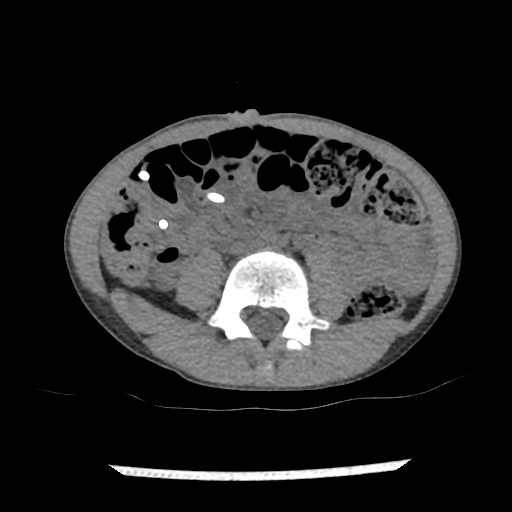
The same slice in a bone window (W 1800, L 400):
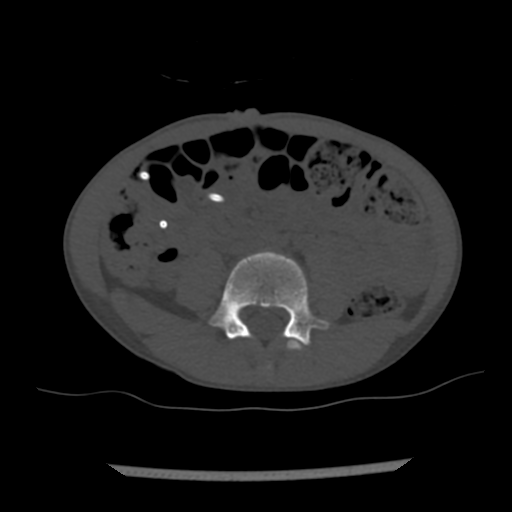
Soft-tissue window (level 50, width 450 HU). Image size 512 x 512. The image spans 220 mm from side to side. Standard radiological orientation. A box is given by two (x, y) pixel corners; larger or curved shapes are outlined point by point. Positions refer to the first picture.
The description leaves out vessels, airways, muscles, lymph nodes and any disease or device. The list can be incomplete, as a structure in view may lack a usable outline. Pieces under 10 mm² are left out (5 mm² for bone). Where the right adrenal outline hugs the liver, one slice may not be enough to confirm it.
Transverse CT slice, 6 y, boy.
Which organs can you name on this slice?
Large intestine and small intestine.
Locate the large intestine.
Outline (176, 142) (180, 144) (180, 150) (169, 163) (152, 161) (137, 172) (146, 185) (142, 194) (153, 226) (152, 270) (171, 287) (159, 292) (130, 286) (118, 280) (102, 260) (99, 245) (102, 219) (112, 196) (134, 164) (147, 153); outline (258, 123) (365, 148) (414, 187) (425, 211) (423, 225) (416, 229) (400, 229) (354, 208) (329, 207) (313, 192) (302, 164) (283, 152) (270, 152) (260, 144) (253, 129); (345, 279)-(405, 320).
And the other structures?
Small intestine: outline (237, 125) (249, 126) (258, 145) (269, 154) (281, 153) (299, 164) (313, 195) (328, 209) (353, 210) (399, 231) (430, 227) (435, 241) (435, 258) (428, 285) (411, 297) (385, 277) (352, 274) (319, 251) (296, 250) (287, 240) (277, 237) (216, 238) (193, 253) (173, 286) (169, 280) (157, 275) (154, 271) (156, 233) (144, 195) (148, 185) (140, 172) (155, 162) (170, 164) (182, 150) (182, 140)
Bones: outline (259, 252) (280, 254) (297, 264) (306, 282) (309, 310) (316, 319) (327, 324) (324, 328) (313, 328) (308, 343) (299, 348) (292, 349) (287, 344) (283, 331) (289, 315) (281, 307) (265, 307) (258, 303) (243, 307) (239, 316) (249, 330) (247, 337) (230, 338) (222, 328) (211, 322) (234, 267) (242, 259)
Skin surface: outline (249, 110) (266, 115) (301, 114) (323, 118) (387, 142) (416, 160) (435, 179) (451, 205) (461, 242) (455, 286) (443, 310) (423, 336) (398, 359) (368, 377) (311, 391) (236, 391) (201, 385) (125, 347) (96, 320) (74, 286) (66, 263) (64, 236) (72, 209) (90, 181) (121, 152) (173, 124) (208, 114)